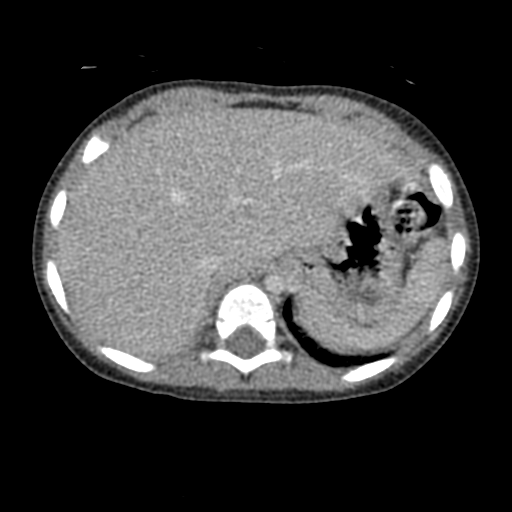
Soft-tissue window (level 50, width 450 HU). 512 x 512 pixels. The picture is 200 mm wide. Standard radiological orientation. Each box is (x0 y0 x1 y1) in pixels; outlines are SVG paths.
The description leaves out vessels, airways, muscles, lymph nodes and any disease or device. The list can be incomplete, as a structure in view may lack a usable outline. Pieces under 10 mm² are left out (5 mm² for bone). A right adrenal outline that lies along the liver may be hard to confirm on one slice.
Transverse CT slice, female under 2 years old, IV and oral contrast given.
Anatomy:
| Structure | Location |
|---|---|
| Liver | outline M236 108L297 112L349 126L381 145L405 174L364 190L349 204L324 239L292 246L269 261L234 262L224 267L211 283L201 316L189 339L174 353L148 358L102 343L81 324L62 272L60 234L74 190L105 152L134 128L170 115Z |
| Vertebral canal | outline M241 327H249L254 329L260 337L259 348L255 353L251 355H240L232 347V335L237 329Z |
| Stomach | outline M371 189H380L385 195L389 219L402 255V278L397 297L387 317L375 324L362 323L341 314L296 270L281 263L284 254L291 250L328 240L356 200Z |
| Left lung | (284 304 290 318); (303 339 314 352) |
| Spleen | outline M435 237H441L445 242L443 277L425 312L398 339L369 349L335 347L318 338L309 329L300 305V295L306 289L314 291L337 315L350 322L366 327H378L386 323L396 308L420 252Z |
| Large bowel | outline M405 178L413 180L442 207L443 211L439 225L433 231L420 237L408 250H404L400 244L390 213L391 204L400 191L398 182Z |
| Bone | (47 261 67 310); (50 190 66 226); (82 136 108 163); (100 347 153 372); outline M245 284L255 286L265 294L269 301L272 311L271 318L274 322L272 346L282 355L278 360L263 363L247 372L226 361L202 357L203 354L207 355L218 349H223L242 359H250L270 347L268 341L248 323L239 325L224 338L218 332L216 322L223 320L218 316L222 301L231 290Z; (343 358 394 381); (429 165 452 206); (429 292 451 330); (451 233 465 270) |
| Body surface (skin) | outline M174 79L352 88L404 108L433 132L451 156L469 194L478 226L479 263L471 296L459 322L422 367L389 389L343 400L296 404L211 402L171 397L116 383L94 373L70 351L44 308L34 278L32 238L42 193L61 157L97 116L141 88Z |